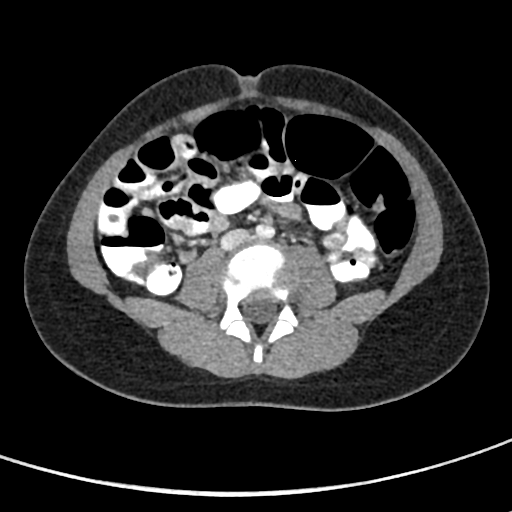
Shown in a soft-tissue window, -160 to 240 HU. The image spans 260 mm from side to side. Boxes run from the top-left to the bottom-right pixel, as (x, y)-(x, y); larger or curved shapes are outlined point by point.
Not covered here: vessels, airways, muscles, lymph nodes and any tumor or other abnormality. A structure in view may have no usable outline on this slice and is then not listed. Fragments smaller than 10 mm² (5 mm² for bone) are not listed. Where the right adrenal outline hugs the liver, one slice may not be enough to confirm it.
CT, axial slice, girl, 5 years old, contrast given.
Anatomy:
| Structure | Location |
|---|---|
| Small intestine | outline (250, 103) (273, 105) (284, 112) (286, 119) (281, 129) (281, 144) (291, 168) (302, 175) (332, 182) (347, 206) (366, 223) (377, 257) (375, 270) (368, 278) (358, 281) (334, 278) (329, 270) (321, 234) (309, 221) (283, 217) (259, 204) (239, 212) (232, 226) (225, 231) (210, 235) (178, 233) (150, 203) (140, 204) (128, 213) (120, 231) (107, 232) (96, 227) (100, 201) (111, 179) (123, 162) (153, 136) (171, 131) (186, 132) (198, 153) (223, 166) (260, 150) (264, 144) (263, 127) (258, 116) (244, 107) |
| Large intestine | outline (145, 206) (155, 212) (164, 223) (181, 268) (179, 285) (167, 295) (153, 293) (117, 276) (105, 262) (98, 245) (99, 232) (121, 233) (126, 227) (128, 216) (139, 213); outline (226, 108) (241, 108) (253, 115) (261, 127) (262, 144) (258, 149) (239, 159) (229, 163) (221, 163) (197, 149) (192, 138) (192, 130) (205, 115); outline (301, 112) (331, 114) (352, 121) (380, 142) (398, 161) (410, 182) (416, 204) (415, 234) (400, 255) (391, 259) (381, 253) (373, 234) (370, 214) (356, 201) (344, 181) (315, 177) (294, 168) (285, 150) (283, 133) (288, 119) |
| Bones | outline (251, 246) (271, 248) (280, 256) (281, 264) (275, 271) (270, 285) (254, 288) (237, 305) (241, 318) (249, 332) (249, 337) (244, 340) (227, 332) (222, 327) (221, 322) (228, 304) (224, 284) (228, 277) (230, 262) (239, 252); (254, 348)-(261, 360); (271, 309)-(296, 339); (276, 290)-(285, 297) |
| Skin surface | outline (204, 64) (219, 64) (241, 72) (256, 72) (281, 64) (303, 64) (337, 72) (389, 104) (438, 155) (475, 218) (489, 269) (488, 301) (479, 331) (462, 359) (444, 376) (401, 399) (346, 411) (258, 406) (160, 407) (125, 399) (92, 385) (70, 371) (45, 346) (32, 323) (24, 297) (26, 250) (44, 206) (84, 150) (131, 99) (170, 74) |